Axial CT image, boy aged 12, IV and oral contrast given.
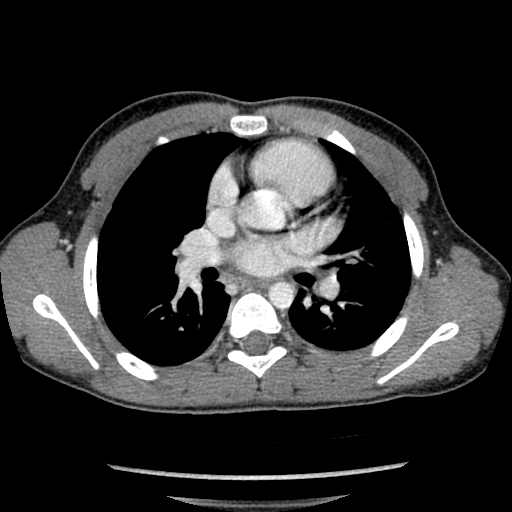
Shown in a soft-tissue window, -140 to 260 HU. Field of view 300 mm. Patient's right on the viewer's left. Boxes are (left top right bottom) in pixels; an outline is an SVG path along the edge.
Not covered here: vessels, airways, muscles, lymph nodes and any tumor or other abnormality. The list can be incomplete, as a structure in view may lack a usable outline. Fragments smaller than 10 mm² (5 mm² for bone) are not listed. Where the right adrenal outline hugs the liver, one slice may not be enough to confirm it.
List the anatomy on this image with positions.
Spinal canal: outline M253 330H260L264 333L267 339V345L265 350L255 354L248 352L245 346L246 338L249 333Z
Right lung: outline M204 134H230L239 142L223 156L209 178L203 222L184 233L171 250L175 259L173 273L177 279L174 294L148 309L142 319L167 304L171 308L169 316H177L180 312L178 302L190 290L197 300L199 330L204 314L202 293L204 284L208 282H218L229 302L217 332L199 354L180 363L160 365L130 350L115 335L104 316L98 292L100 235L124 185L153 151L177 140Z; 67.3 cm²
Left lung: outline M327 143L350 154L382 188L401 219L409 256V286L392 321L368 343L342 349L306 339L290 318V308L298 300L306 311L316 306L332 325L336 313L333 306L344 311L348 304L362 305L339 298L346 291L338 277L340 270L360 262L373 265L363 255L368 251L364 245L347 251L328 252L346 226L354 195L348 176Z; 37.8 cm²
Heart: outline M277 134H300L320 143L347 180L350 204L338 235L313 260L287 275L255 277L233 268L217 248L206 224V201L212 177L230 153L243 144Z; 55.7 cm²
Esophagus: (238 279 267 288)
Bones: outline M39 294L47 296L54 303L57 310L67 322L72 331L97 363V368H95L79 350L66 329L59 322L54 319L44 317L35 310L33 306V300Z; outline M93 239L96 240L95 283L97 295V314L95 316L90 312L87 306L83 289L84 259L88 246Z; outline M123 352L131 354L150 366L156 376L155 378L147 380L142 379L126 370L117 359V354Z; outline M275 347H281L286 352L268 367L260 376H258L241 364L232 361L228 357V354L235 350L243 352L248 356H264Z; outline M250 293L260 295L269 303L271 312L280 325L278 331L267 333L259 329H253L241 337H235L231 334V311L243 296Z; outline M235 116H262L265 119L266 123L265 129L260 133L239 134L231 126V120Z; (327 130 354 152); outline M401 318H405L406 323L403 331L397 340L384 352L375 356L372 355L373 347L379 338L392 324Z; outline M448 322H453L458 326L457 332L452 337L446 340L437 341L428 346L418 358L407 367L382 383L378 382L380 378L387 375L409 359L441 325Z; outline M406 215L414 223L418 231L423 249V264L421 272L418 276L415 274L413 270L410 256L408 239L404 225V217Z
Skin surface: outline M181 90L212 92L241 100L285 96L341 100L386 118L414 139L431 163L452 217L510 273V298L483 370L470 382L433 396L303 411L189 415L115 405L60 383L29 366L18 349L1 300V237L54 194L80 148L101 123L137 100Z